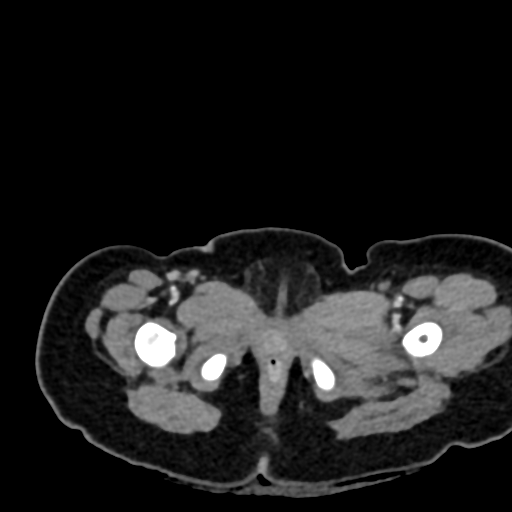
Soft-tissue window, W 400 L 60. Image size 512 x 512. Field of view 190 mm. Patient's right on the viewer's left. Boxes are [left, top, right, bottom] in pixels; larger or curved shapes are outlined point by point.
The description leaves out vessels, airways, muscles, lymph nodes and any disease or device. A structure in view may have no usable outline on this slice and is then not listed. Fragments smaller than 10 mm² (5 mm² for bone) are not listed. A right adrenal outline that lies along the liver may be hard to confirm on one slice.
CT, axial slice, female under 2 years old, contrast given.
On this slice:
The right proximal femur is at [134, 323, 176, 367]; 2.0 cm². Rectum: [263, 355, 284, 385]. The left proximal femur is at [402, 322, 442, 356]; 1.4 cm². Other bones: [201, 354, 225, 380]; [312, 359, 334, 389]. Skin surface at outline 246,228 293,228 315,234 336,246 351,268 364,263 373,246 400,238 458,232 510,243 510,436 475,447 456,445 418,471 403,471 370,481 300,487 281,481 259,481 245,487 216,491 193,487 164,471 123,461 71,429 52,410 36,373 36,342 42,316 52,291 68,269 87,254 108,246 128,244 153,250 174,250.